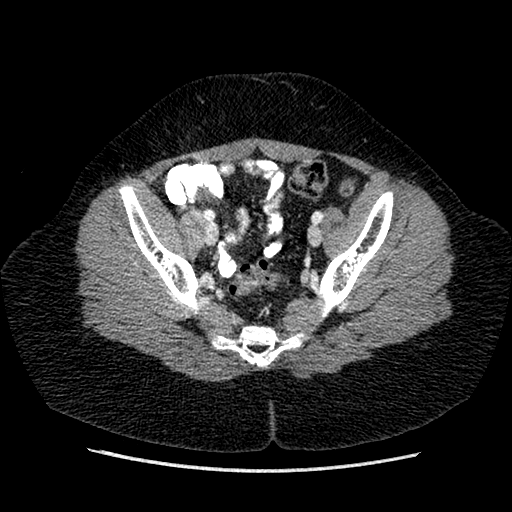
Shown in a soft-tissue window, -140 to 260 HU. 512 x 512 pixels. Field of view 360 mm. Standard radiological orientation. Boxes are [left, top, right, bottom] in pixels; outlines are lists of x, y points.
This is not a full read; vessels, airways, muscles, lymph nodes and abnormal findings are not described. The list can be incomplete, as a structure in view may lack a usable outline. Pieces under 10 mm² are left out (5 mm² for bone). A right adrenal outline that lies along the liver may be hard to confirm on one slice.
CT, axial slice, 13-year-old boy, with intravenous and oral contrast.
Outlined structures:
Large intestine: [165, 164, 188, 211]; [236, 258, 287, 291]; [287, 159, 328, 199]; [339, 176, 355, 196]
Small intestine: outline 222,162 231,162 235,166 234,171 230,175 221,176 223,181 222,197 218,198 205,187 198,186 195,191 195,201 193,203 190,203 187,200 186,191 182,182 182,177 186,171 195,164 212,164 217,167; outline 240,206 243,206 247,209 250,217 250,224 247,232 241,241 236,244 231,244 226,248 227,252 235,261 236,264 235,271 229,277 226,278 223,277 218,270 219,254 217,246 229,229 238,229 238,223 234,216 234,211; outline 243,158 270,160 279,166 284,173 284,180 279,188 284,195 279,207 279,211 283,218 281,232 282,247 272,257 266,257 263,254 264,247 262,245 262,237 266,228 267,216 258,203 260,199 262,200 266,197 270,182 258,174 246,173 240,164
Rectum: [226, 280, 250, 297]
Bones: outline 124,186 134,188 136,198 160,243 172,253 182,257 191,266 198,283 195,292 197,302 195,309 178,300 139,248 119,191; outline 247,326 270,328 275,333 278,340 274,342 273,348 275,350 282,346 282,342 288,338 297,334 303,335 299,338 300,344 298,346 282,350 264,366 259,366 255,362 249,362 235,350 228,348 216,348 212,343 218,336 223,336 227,339 233,340 235,344 241,348 242,342 239,340 242,330 with a hole 256,341 268,344 270,347 265,352 260,354 253,352 252,357 248,354 249,350 246,345; outline 386,192 392,194 392,213 384,240 359,273 349,293 342,301 343,304 340,302 334,305 323,316 322,309 325,301 318,292 327,267 335,257 344,252 357,239 373,205
Skin surface: outline 276,71 308,74 340,89 412,148 462,202 510,233 510,294 493,349 475,386 462,402 418,429 384,441 321,452 289,451 274,446 243,454 174,449 122,437 58,412 41,394 18,349 1,294 1,264 24,239 60,209 84,167 116,135 164,96 205,76